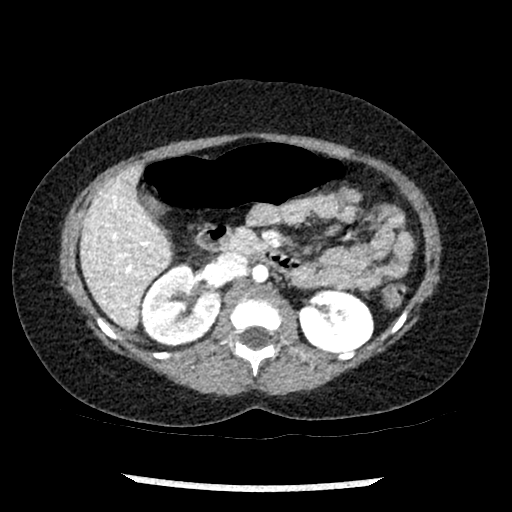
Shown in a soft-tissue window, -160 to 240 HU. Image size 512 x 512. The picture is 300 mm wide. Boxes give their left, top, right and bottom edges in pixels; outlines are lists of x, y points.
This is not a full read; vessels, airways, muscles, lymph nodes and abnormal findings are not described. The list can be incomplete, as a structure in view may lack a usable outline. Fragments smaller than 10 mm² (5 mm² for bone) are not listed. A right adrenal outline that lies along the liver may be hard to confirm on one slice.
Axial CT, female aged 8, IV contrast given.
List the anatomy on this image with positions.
Liver: outline (139, 162) (142, 166) (133, 182) (132, 195) (166, 239) (172, 262) (146, 288) (136, 328) (128, 331) (114, 322) (93, 298) (82, 272) (79, 248) (84, 220) (93, 198) (117, 173)
Gallbladder: outline (134, 188) (160, 203) (164, 208) (161, 214) (156, 216) (150, 216) (137, 202) (134, 196)
Large intestine: outline (258, 141) (281, 142) (335, 157) (345, 163) (347, 171) (341, 178) (281, 205) (254, 202) (241, 208) (218, 210) (171, 207) (162, 202) (140, 177) (143, 168) (153, 160) (186, 154) (216, 158) (237, 146); left=381, top=279, right=408, bottom=310
Right kidney: outline (178, 265) (189, 266) (194, 277) (194, 287) (188, 293) (175, 293) (171, 297) (173, 300) (183, 301) (188, 313) (203, 293) (213, 290) (220, 295) (220, 306) (212, 325) (201, 337) (179, 345) (166, 345) (151, 338) (144, 330) (141, 307) (151, 285) (163, 273)
Duodenum: outline (220, 223) (227, 224) (237, 239) (248, 242) (261, 240) (268, 245) (291, 255) (300, 263) (288, 271) (282, 271) (269, 263) (241, 251) (223, 249) (213, 252) (201, 247) (196, 242) (197, 236) (209, 226)
Pancreas: left=234, top=226, right=258, bottom=240
Small intestine: outline (341, 181) (362, 191) (362, 204) (366, 208) (373, 208) (382, 201) (403, 206) (407, 229) (415, 241) (409, 271) (405, 277) (389, 278) (371, 290) (296, 289) (285, 282) (285, 273) (329, 247) (356, 242) (364, 234) (334, 219) (290, 230) (281, 226) (253, 227) (245, 223) (245, 218) (256, 203) (281, 207)
Left kidney: outline (317, 291) (342, 291) (363, 302) (373, 320) (373, 332) (370, 338) (361, 346) (347, 352) (325, 351) (312, 344) (302, 330) (299, 313) (309, 297)
Bones: left=98, top=319, right=116, bottom=338; left=154, top=352, right=169, bottom=358; left=230, top=299, right=280, bottom=331; outline (236, 342) (254, 351) (260, 350) (271, 345) (274, 349) (274, 354) (272, 356) (263, 358) (259, 362) (257, 371) (254, 374) (250, 362) (245, 358) (239, 356) (235, 352); left=339, top=352, right=353, bottom=359; left=392, top=313, right=405, bottom=331
Skin surface: outline (238, 79) (318, 86) (373, 104) (417, 134) (447, 164) (471, 197) (485, 233) (489, 261) (483, 316) (463, 363) (446, 382) (425, 397) (383, 413) (344, 419) (310, 421) (253, 410) (202, 427) (160, 427) (119, 419) (84, 404) (50, 374) (31, 346) (14, 300) (12, 264) (24, 210) (47, 172) (92, 130) (138, 104) (178, 90)